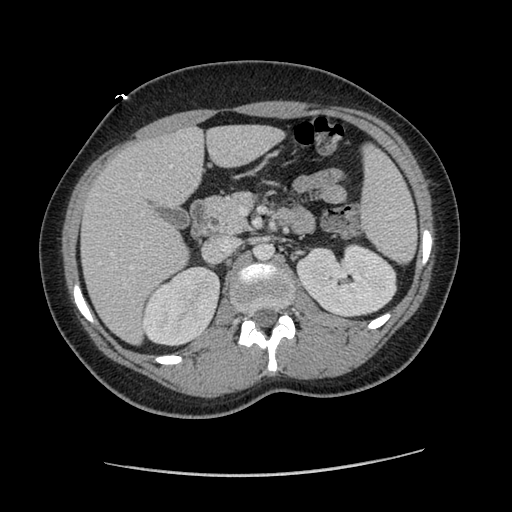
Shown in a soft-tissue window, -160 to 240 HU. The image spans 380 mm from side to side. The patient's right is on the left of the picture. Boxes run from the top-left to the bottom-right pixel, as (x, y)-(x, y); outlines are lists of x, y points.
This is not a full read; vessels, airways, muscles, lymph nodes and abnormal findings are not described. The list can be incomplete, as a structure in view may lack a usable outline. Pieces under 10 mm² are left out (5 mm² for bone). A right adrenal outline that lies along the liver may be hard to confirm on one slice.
Axial CT, 16-year-old boy, with intravenous contrast.
Structures:
Liver at outline (187, 126) (198, 127) (203, 134) (201, 178) (182, 202) (150, 201) (149, 205) (176, 230) (188, 258) (184, 265) (159, 281) (148, 293) (141, 306) (142, 340) (130, 343) (104, 322) (88, 290) (81, 247) (84, 205) (98, 176) (118, 153) (141, 140) (170, 134); (207, 126)-(284, 167). The right kidney is at outline (197, 267) (211, 270) (218, 280) (216, 305) (209, 322) (198, 335) (182, 343) (166, 344) (152, 340) (146, 334) (143, 325) (145, 308) (150, 296) (178, 273). Gallbladder: (154, 205)-(189, 227). The duodenum is at (190, 199)-(211, 235); (277, 205)-(316, 235). Pancreas: (213, 192)-(253, 233). Spinal canal: (253, 309)-(277, 326). Small intestine at (293, 168)-(346, 203). The large intestine is at (293, 115)-(347, 155); (320, 201)-(361, 239). Left kidney at outline (349, 245) (366, 248) (386, 260) (393, 269) (396, 282) (386, 302) (377, 309) (358, 316) (342, 316) (324, 308) (305, 289) (297, 271) (298, 263) (310, 252) (326, 249) (339, 261). Spleen: outline (365, 144) (376, 147) (390, 160) (403, 179) (411, 198) (417, 238) (415, 249) (407, 263) (385, 255) (362, 228) (360, 206) (365, 176) (362, 148). Bones at outline (76, 287) (79, 289) (83, 300) (89, 310) (91, 315) (90, 320) (81, 312) (76, 304) (74, 298) (74, 289); (157, 356)-(180, 364); outline (283, 316) (287, 316) (290, 318) (295, 331) (291, 338) (283, 337) (279, 341) (274, 352) (275, 369) (271, 370) (268, 367) (269, 355) (268, 350) (265, 347) (261, 347) (255, 343) (250, 345) (244, 345) (240, 342) (242, 325) (244, 322) (248, 320) (253, 322) (255, 329) (261, 333) (266, 340) (268, 340) (271, 337) (274, 329) (279, 324) (280, 318); (244, 264)-(270, 276); (369, 315)-(389, 328); (422, 231)-(431, 261). The skin surface is at outline (234, 60) (288, 62) (331, 72) (366, 90) (409, 121) (437, 154) (453, 190) (459, 218) (457, 266) (441, 313) (426, 342) (403, 369) (385, 381) (361, 391) (332, 397) (272, 393) (238, 411) (218, 417) (170, 417) (136, 407) (114, 394) (87, 369) (68, 345) (52, 317) (42, 284) (40, 231) (50, 199) (64, 173) (102, 119) (122, 97) (174, 70).